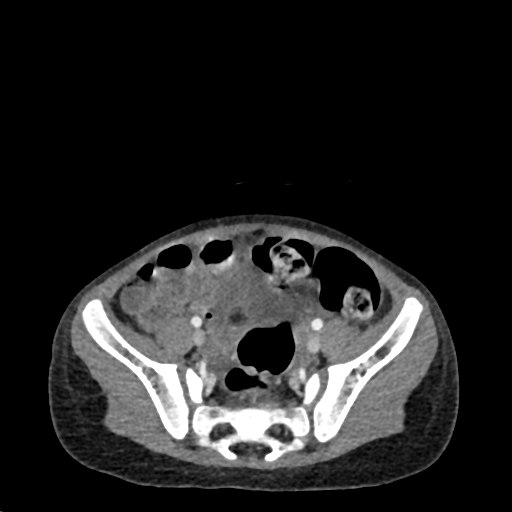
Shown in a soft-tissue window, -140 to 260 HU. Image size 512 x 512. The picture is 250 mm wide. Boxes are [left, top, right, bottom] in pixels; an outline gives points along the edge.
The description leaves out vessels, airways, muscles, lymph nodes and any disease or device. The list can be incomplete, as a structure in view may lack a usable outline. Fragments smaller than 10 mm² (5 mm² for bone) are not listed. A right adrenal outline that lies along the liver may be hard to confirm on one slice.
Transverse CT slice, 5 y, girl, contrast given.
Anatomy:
The large bowel is at outline 175,242 185,243 193,250 201,273 199,292 187,310 169,318 155,330 149,330 139,325 123,310 120,294 127,280 138,268; [194, 303, 214, 320]; outline 237,304 245,309 253,324 267,325 284,320 290,323 295,336 296,350 291,364 283,373 273,376 266,375 237,361 235,349 243,329 230,327 225,318 228,309; outline 275,235 302,238 317,248 342,245 359,254 373,267 381,283 382,295 377,311 365,319 350,319 322,308 317,292 311,287 278,290 270,286 249,261 246,250 252,242. Small bowel at [199, 237, 235, 274]. The bladder is at outline 238,265 244,265 255,270 261,275 269,288 286,295 293,304 292,312 278,320 257,323 241,302 234,303 223,311 220,310 214,298 214,287 225,271. Rectum at [222, 366, 271, 394]. Bone at outline 92,300 99,300 109,322 134,349 152,361 176,365 175,370 188,410 187,431 183,437 176,438 166,429 142,381 124,363 105,350 88,331 82,313; [186, 369, 202, 403]; outline 200,406 219,406 230,411 302,408 307,416 309,428 304,435 297,436 285,423 274,422 263,432 268,439 289,446 297,438 302,445 268,461 265,457 273,450 268,443 262,440 238,439 227,447 235,455 235,458 229,459 212,444 235,436 236,429 229,421 219,421 207,433 209,444 202,444 200,442 202,437 194,430 192,423 194,413; [304, 374, 319, 403]; outline 410,297 415,298 422,309 407,343 365,383 336,433 325,441 320,441 314,434 314,409 326,390 328,368 351,361 373,346 389,329 406,299. The body surface (skin) is at outline 236,212 288,214 330,226 397,264 428,289 449,328 459,379 455,426 445,449 432,464 409,477 373,487 280,493 137,485 91,469 66,451 56,435 50,415 48,372 54,334 69,303 90,281 142,248 191,223.